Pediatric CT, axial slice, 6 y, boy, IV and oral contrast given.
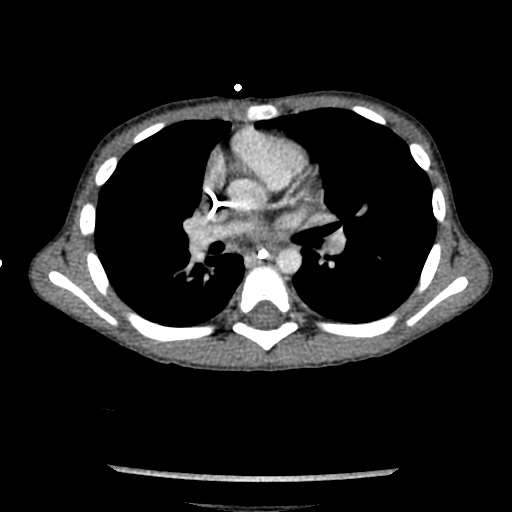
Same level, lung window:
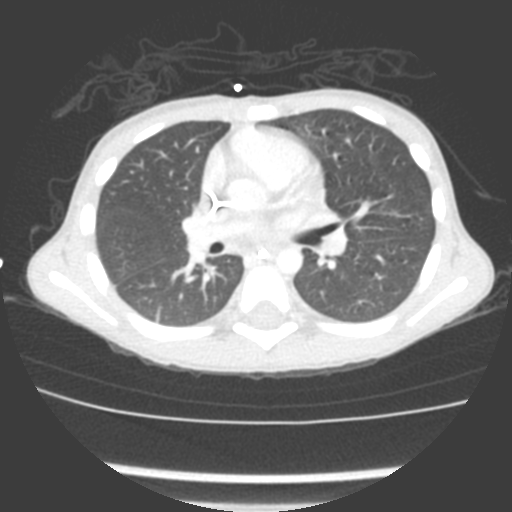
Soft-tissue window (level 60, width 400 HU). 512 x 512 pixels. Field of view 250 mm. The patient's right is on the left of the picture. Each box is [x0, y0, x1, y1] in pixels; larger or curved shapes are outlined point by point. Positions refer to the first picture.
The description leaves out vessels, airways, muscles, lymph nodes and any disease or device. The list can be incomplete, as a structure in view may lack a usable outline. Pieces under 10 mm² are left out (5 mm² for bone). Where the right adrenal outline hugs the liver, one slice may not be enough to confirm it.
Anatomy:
[{"structure": "right lung", "location": ["outline 189,120 221,120 230,125 209,151 199,200 191,214 181,222 187,237 189,258 171,277 182,274 187,282 191,282 194,279 192,271 196,265 201,265 204,269 201,277 203,289 217,273 216,267 207,263 208,257 217,255 210,252 215,242 223,245 221,254 241,257 243,274 225,305 211,317 192,325 165,325 140,314 116,291 96,246 96,210 102,187 134,146 173,124"], "area": "45.4 cm²"},
{"structure": "heart", "location": ["outline 248,128 266,128 291,136 310,152 321,174 322,196 317,210 303,228 278,245 231,245 213,230 202,208 202,179 211,152 230,134"], "area": "27.7 cm²"},
{"structure": "spinal canal", "location": ["outline 262,301 268,301 272,303 279,309 282,314 281,323 273,329 260,330 254,328 250,324 248,317 250,311 255,305"]},
{"structure": "esophagus", "location": ["[255, 246, 271, 262]"]},
{"structure": "left lung", "location": ["outline 320,108 348,110 389,129 406,144 431,187 435,235 419,277 410,293 394,309 369,321 340,321 318,312 299,295 293,282 304,258 303,246 295,241 295,237 307,230 342,221 326,204 322,169 312,153 288,131 263,123 with a hole 364,201 370,204 368,211 360,218 354,218 with a hole 341,222 348,239 346,247 334,258 336,266 333,269 319,266 318,256 312,248"], "area": "51.2 cm²"},
{"structure": "bones", "location": ["outline 52,271 56,271 66,277 99,308 111,316 116,321 116,323 110,323 90,307 79,296 77,296 68,289 63,288 52,282 49,278 49,274", "[79, 205, 94, 233]", "outline 89,254 93,254 98,259 105,273 107,284 105,286 105,291 103,293 99,291 90,275 87,265 87,258", "[95, 158, 116, 184]", "outline 132,316 137,316 148,322 165,327 204,327 209,328 210,331 209,333 197,338 162,341 144,335 132,323", "[134, 124, 162, 141]", "outline 238,323 244,324 253,329 264,331 276,330 285,323 294,323 297,327 268,349 265,349 255,341 236,332 233,327", "outline 264,267 268,267 273,270 278,275 284,286 287,294 287,302 289,305 285,311 282,311 268,299 259,300 251,309 246,312 241,308 240,304 242,292 247,276 254,269", "[248, 105, 276, 119]", "outline 386,318 393,319 389,328 384,332 373,336 347,336 328,331 324,327 324,325 327,324 369,324", "[354, 107, 384, 123]", "outline 459,277 464,277 467,280 467,284 461,291 453,293 438,302 413,324 409,325 407,323 409,319 419,312 439,293", "[410, 144, 429, 169]", "outline 436,245 439,246 440,249 439,261 430,282 424,289 421,290 420,286 422,270 432,248", "[432, 189, 445, 220]"]},
{"structure": "skin surface", "location": ["outline 310,92 355,92 372,96 404,110 429,133 443,162 459,219 491,269 489,286 472,307 426,335 370,359 285,371 210,371 162,363 131,351 75,321 36,294 30,281 32,261 64,221 95,148 117,126 147,110 180,100 208,96 268,99"]}]